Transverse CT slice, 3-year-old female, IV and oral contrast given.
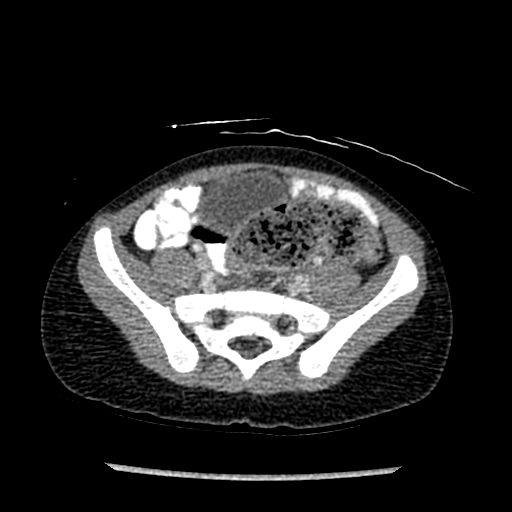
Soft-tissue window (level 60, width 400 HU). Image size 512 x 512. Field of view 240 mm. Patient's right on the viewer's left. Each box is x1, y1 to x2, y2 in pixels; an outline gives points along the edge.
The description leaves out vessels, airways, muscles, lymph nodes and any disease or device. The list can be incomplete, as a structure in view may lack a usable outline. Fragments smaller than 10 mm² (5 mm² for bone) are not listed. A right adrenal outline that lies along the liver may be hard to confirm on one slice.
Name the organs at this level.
Small intestine, large intestine and urinary bladder.
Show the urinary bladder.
Outline [250, 173, 270, 174, 286, 183, 287, 190, 280, 198, 227, 232, 197, 217, 201, 194, 207, 184, 219, 179].
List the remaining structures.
Small intestine: outline [182, 183, 200, 185, 193, 217, 201, 224, 223, 234, 226, 239, 223, 258, 227, 273, 225, 276, 211, 266, 199, 243, 190, 242, 175, 248, 151, 251, 140, 248, 134, 242, 133, 227, 139, 215, 163, 190]; outline [287, 174, 336, 184, 361, 193, 375, 208, 380, 223, 378, 225, 376, 224, 356, 204, 348, 199, 342, 197, 328, 198, 318, 194, 306, 192, 292, 193, 290, 191, 290, 182, 286, 176]
Large intestine: outline [299, 195, 344, 201, 354, 206, 377, 229, 383, 242, 380, 258, 364, 266, 318, 253, 303, 269, 292, 272, 279, 290, 239, 283, 226, 267, 226, 254, 233, 235, 274, 205]
Skeleton: outline [102, 228, 110, 230, 114, 251, 130, 279, 150, 299, 168, 307, 179, 330, 194, 345, 198, 359, 193, 369, 180, 372, 172, 366, 160, 337, 148, 319, 105, 273, 100, 265, 94, 241, 95, 233]; outline [254, 290, 314, 305, 329, 315, 328, 322, 319, 331, 305, 332, 298, 328, 298, 320, 289, 313, 268, 315, 255, 311, 234, 311, 224, 307, 213, 307, 204, 313, 202, 321, 186, 322, 179, 317, 175, 310, 175, 299, 181, 296, 196, 293, 223, 294, 229, 291]; outline [244, 316, 258, 317, 267, 322, 282, 337, 299, 333, 303, 336, 303, 340, 290, 354, 265, 361, 246, 379, 243, 377, 239, 367, 229, 358, 209, 351, 194, 328, 200, 324, 205, 324, 214, 331, 222, 330, 236, 318] with a hole [253, 332, 267, 337, 272, 343, 272, 347, 269, 350, 256, 358, 244, 359, 226, 345, 231, 337, 250, 335]; outline [402, 255, 410, 258, 415, 266, 417, 285, 386, 304, 361, 324, 342, 344, 331, 359, 326, 371, 321, 375, 311, 378, 304, 375, 299, 367, 301, 353, 320, 340, 337, 322, 367, 305, 388, 282]
Outer skin contour: outline [235, 143, 291, 145, 325, 154, 375, 182, 425, 227, 445, 271, 453, 329, 443, 371, 435, 386, 422, 399, 393, 411, 327, 427, 258, 428, 196, 424, 133, 413, 81, 397, 57, 378, 43, 350, 40, 316, 50, 272, 68, 241, 102, 206, 150, 174, 192, 154]